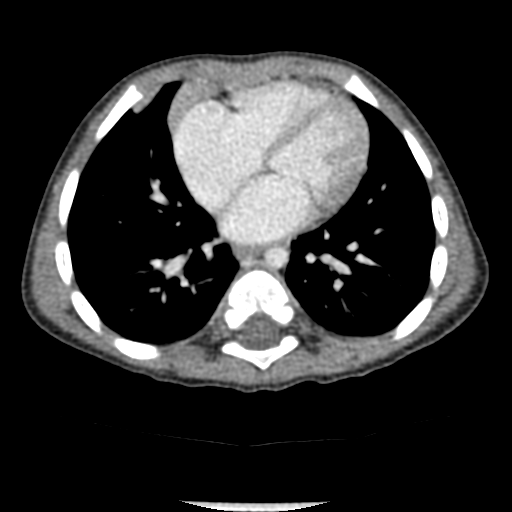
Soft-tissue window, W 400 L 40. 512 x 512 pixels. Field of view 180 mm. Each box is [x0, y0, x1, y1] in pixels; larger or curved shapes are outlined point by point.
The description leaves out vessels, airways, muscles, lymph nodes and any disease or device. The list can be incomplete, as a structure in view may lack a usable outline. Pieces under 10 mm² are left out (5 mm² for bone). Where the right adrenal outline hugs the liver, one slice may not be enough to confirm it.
Pediatric CT, axial slice, girl, younger than 2 years, IV and oral contrast given.
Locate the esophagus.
At [238, 248, 259, 259].
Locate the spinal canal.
At [239, 319, 279, 347].
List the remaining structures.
Right lung: outline 172,83 177,86 167,107 165,125 173,161 187,193 213,222 214,232 210,238 196,247 211,263 216,258 215,249 224,245 237,267 208,318 194,331 166,338 132,336 110,326 82,291 72,263 68,237 70,212 80,178 100,143 126,113 139,115 165,86 with a hole 148,174 162,181 162,190 172,202 162,214 155,210 157,205 145,197 149,191 with a hole 190,246 194,253 186,266 193,279 213,276 214,280 199,286 198,293 192,296 174,279 168,286 168,301 163,305 155,294 147,293 149,285 163,282 162,275 132,273 147,267 149,257 160,257 166,253 173,255
Left lung: outline 360,103 380,113 405,142 423,178 433,225 433,247 425,288 416,303 397,322 381,330 346,328 318,321 286,280 294,252 293,243 318,230 323,241 329,240 331,234 327,224 350,201 368,172 372,135 with a hole 354,238 359,241 362,251 402,283 400,288 388,279 384,271 358,265 351,260 351,255 343,247 with a hole 309,249 316,253 329,251 352,265 354,274 345,278 346,284 340,294 356,315 354,318 343,315 339,300 331,290 334,275 317,262 312,265 303,262 302,256
Heart: outline 276,81 319,85 349,99 365,122 368,151 359,181 333,212 283,241 253,246 225,234 191,193 178,169 173,140 178,123 195,106 222,100 250,86
Bones: [55, 243, 71, 283]; [59, 172, 77, 223]; [72, 292, 99, 331]; outline 132,85 142,96 131,105 103,135 98,136 98,128 117,102; [115, 339, 155, 359]; outline 288,336 291,336 297,342 296,345 286,353 273,360 265,368 261,368 249,360 227,353 223,350 223,347 226,344 235,343 246,350 263,351 279,346 282,340; [225, 270, 292, 327]; [345, 75, 376, 105]; [396, 299, 430, 338]; [404, 131, 431, 177]; [431, 247, 447, 286]; [432, 197, 447, 235]
Skin surface: outline 284,50 325,54 361,67 392,91 425,131 460,193 485,255 485,288 471,313 440,339 369,373 268,391 197,387 161,381 76,349 44,330 29,313 22,293 26,249 56,164 94,105 123,78 156,62 189,54